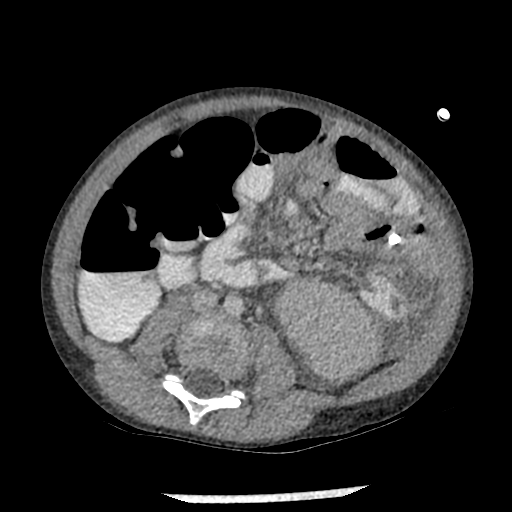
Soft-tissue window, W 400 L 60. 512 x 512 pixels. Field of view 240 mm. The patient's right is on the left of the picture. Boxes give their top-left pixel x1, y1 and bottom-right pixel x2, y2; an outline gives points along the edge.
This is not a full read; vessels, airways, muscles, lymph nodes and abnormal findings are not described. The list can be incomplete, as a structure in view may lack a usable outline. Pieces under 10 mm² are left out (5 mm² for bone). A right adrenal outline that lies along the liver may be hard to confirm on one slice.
Axial CT image, boy, 5 years old, contrast-enhanced.
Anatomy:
- Large intestine: outline [213, 115, 240, 117, 249, 123, 255, 134, 256, 145, 251, 159, 234, 186, 240, 206, 239, 215, 216, 238, 187, 251, 162, 255, 156, 271, 161, 300, 131, 339, 124, 342, 98, 339, 84, 323, 76, 293, 80, 241, 97, 199, 113, 178, 155, 139]; outline [296, 278, 315, 278, 342, 286, 365, 305, 379, 325, 383, 338, 381, 356, 370, 369, 353, 379, 332, 382, 319, 377, 306, 365, 280, 330, 273, 312, 278, 289]; about 68.5 cm² on this slice
- Small intestine: outline [282, 107, 309, 111, 370, 144, 402, 174, 427, 214, 439, 254, 439, 297, 424, 332, 394, 359, 381, 362, 384, 334, 379, 321, 364, 301, 352, 289, 339, 283, 335, 276, 338, 270, 365, 266, 370, 257, 358, 252, 325, 250, 323, 242, 328, 217, 323, 208, 312, 200, 301, 204, 297, 214, 280, 227, 271, 247, 271, 259, 294, 272, 294, 277, 247, 288, 197, 280, 171, 291, 165, 290, 158, 281, 160, 263, 165, 255, 200, 252, 220, 238, 241, 216, 236, 186, 257, 148, 256, 119, 264, 112]; about 68.3 cm² on this slice
- Skeleton: outline [167, 375, 176, 376, 180, 380, 179, 383, 183, 388, 198, 399, 220, 398, 225, 395, 230, 395, 235, 390, 241, 392, 244, 396, 239, 399, 240, 404, 237, 407, 222, 407, 212, 409, 204, 413, 194, 424, 192, 424, 190, 422, 190, 413, 185, 404, 163, 386, 163, 382, 165, 381, 165, 377]
- Outer skin contour: outline [241, 86, 273, 88, 335, 104, 365, 118, 399, 140, 429, 167, 451, 197, 467, 233, 473, 266, 469, 311, 457, 346, 438, 378, 412, 405, 389, 419, 342, 435, 245, 451, 152, 435, 106, 412, 76, 382, 57, 353, 46, 326, 41, 297, 42, 263, 54, 222, 71, 190, 102, 150, 133, 123, 173, 100, 197, 92]